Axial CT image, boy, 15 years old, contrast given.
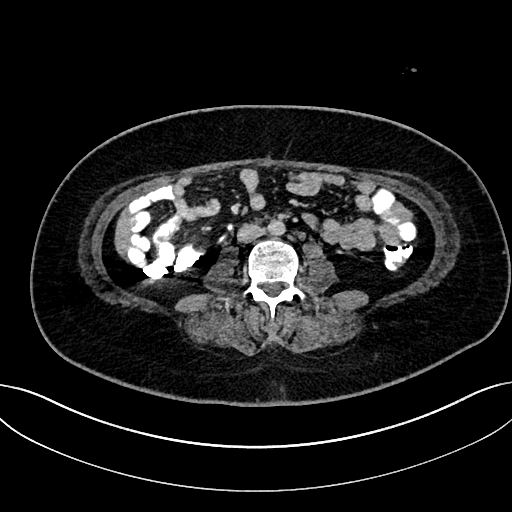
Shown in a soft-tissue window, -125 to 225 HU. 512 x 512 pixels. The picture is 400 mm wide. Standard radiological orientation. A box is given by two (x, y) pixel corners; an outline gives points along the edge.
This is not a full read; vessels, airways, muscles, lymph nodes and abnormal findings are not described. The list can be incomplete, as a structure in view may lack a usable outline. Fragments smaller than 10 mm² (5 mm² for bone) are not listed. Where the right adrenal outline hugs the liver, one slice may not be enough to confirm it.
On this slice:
Liver: (115, 208)-(129, 257); about 3.5 cm² on this slice. Small intestine: outline (185, 176) (192, 177) (192, 181) (184, 187) (183, 198) (186, 204) (189, 207) (201, 206) (208, 199) (217, 198) (220, 204) (219, 212) (191, 221) (184, 219) (169, 239) (174, 249) (174, 261) (171, 265) (166, 265) (156, 258) (152, 235) (156, 227) (170, 217) (176, 209) (168, 198) (159, 199) (150, 204) (145, 210) (149, 213) (151, 220) (138, 233) (140, 237) (147, 237) (150, 242) (145, 253) (148, 264) (143, 267) (135, 266) (128, 258) (129, 203); outline (244, 168) (254, 170) (257, 174) (258, 181) (255, 191) (257, 193) (262, 194) (265, 200) (265, 204) (260, 210) (253, 210) (251, 208) (248, 191) (246, 186) (239, 177) (241, 169); (285, 171)-(343, 195); outline (350, 180) (371, 182) (378, 188) (390, 191) (395, 199) (412, 213) (412, 222) (416, 229) (415, 237) (408, 241) (402, 239) (400, 243) (393, 243) (385, 241) (375, 231) (376, 244) (369, 251) (354, 247) (344, 249) (337, 242) (334, 244) (326, 242) (303, 220) (302, 212) (314, 214) (322, 223) (326, 218) (330, 218) (346, 225) (363, 217) (372, 219) (376, 224) (382, 222) (375, 212) (364, 212) (356, 206) (354, 195) (363, 193); about 55.6 cm² on this slice. Large intestine at (143, 259)-(167, 278); outline (187, 242) (191, 242) (201, 246) (205, 249) (206, 252) (201, 254) (190, 266) (187, 266) (180, 271) (176, 271) (174, 270) (173, 265) (176, 261) (179, 250); outline (229, 223) (231, 224) (229, 232) (224, 240) (218, 244) (217, 242) (220, 237) (227, 231); (383, 243)-(412, 271); about 9.9 cm² on this slice. Skeleton at outline (269, 241) (286, 244) (295, 252) (297, 271) (292, 285) (303, 294) (302, 298) (295, 293) (290, 300) (278, 302) (275, 306) (273, 317) (270, 307) (265, 301) (255, 300) (252, 293) (246, 291) (252, 282) (248, 273) (250, 253) (259, 243) with a hole (279, 280) (286, 281) (290, 286) (274, 298) (267, 296) (256, 286) (261, 281). The outer skin contour is at outline (243, 104) (320, 106) (371, 114) (414, 128) (459, 155) (484, 185) (510, 247) (510, 298) (492, 332) (474, 347) (402, 383) (358, 397) (316, 405) (237, 407) (221, 403) (186, 403) (122, 387) (65, 361) (40, 331) (30, 296) (34, 244) (44, 213) (63, 179) (90, 151) (125, 130) (180, 112).